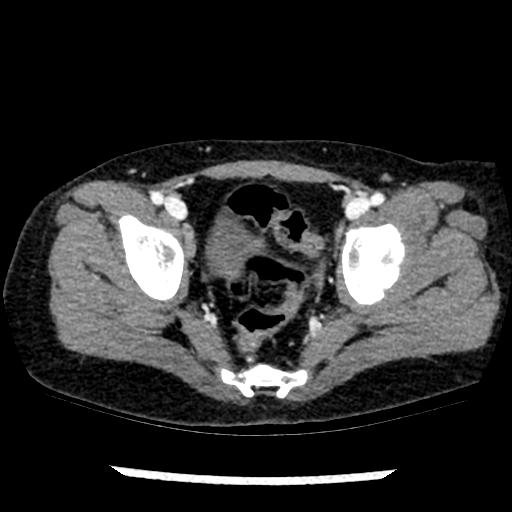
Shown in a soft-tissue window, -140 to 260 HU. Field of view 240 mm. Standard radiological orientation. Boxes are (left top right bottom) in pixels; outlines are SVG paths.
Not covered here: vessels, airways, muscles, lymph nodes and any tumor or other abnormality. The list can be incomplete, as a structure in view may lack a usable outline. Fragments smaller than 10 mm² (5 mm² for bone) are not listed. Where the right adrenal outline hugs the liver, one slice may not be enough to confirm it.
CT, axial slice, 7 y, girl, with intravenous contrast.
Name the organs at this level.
Large intestine and urinary bladder.
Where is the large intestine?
Outline M248 182H264L278 186L289 195L295 209L304 211L310 223L309 228L320 234L324 241L323 250L318 257H309L287 249L275 239L270 228L263 233L250 220L237 221L222 210L221 204L224 198L237 186Z; outline M259 251L272 252L295 261L306 273L309 286L292 321L268 337L259 351L251 355L234 348L233 316L247 305H277L287 288L285 283L257 287L244 301H238L228 294L226 285L231 274L244 257Z; 20.4 cm².
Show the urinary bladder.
Outline M219 213L258 237L263 243L260 247L241 255L235 265L229 269L212 267L206 263L204 258L208 232L214 218Z; 4.5 cm².
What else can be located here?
- Bones: outline M124 215L133 216L147 226L163 230L177 240L183 253L184 263L180 283L170 298L161 300L151 297L138 285L130 273L119 226V220Z; outline M258 365H267L274 369L288 373L304 370L307 377L303 384L293 386L283 397H279L276 394L280 387L278 385L257 386L252 384L250 389L253 394L251 396H246L236 386L222 380V369H225L237 376Z; outline M389 223L399 232L400 241L404 246V255L398 265V278L390 287L383 290L384 295L381 299L371 304H360L349 293L341 267L346 233L351 229L377 227Z
- Skin surface: outline M201 139L332 140L381 148L419 160L473 159L488 164L496 173L510 210V301L491 353L477 378L455 391L386 411L328 422L263 427H194L161 423L105 409L41 384L24 362L1 299V283L28 215L53 189L110 159L152 146Z